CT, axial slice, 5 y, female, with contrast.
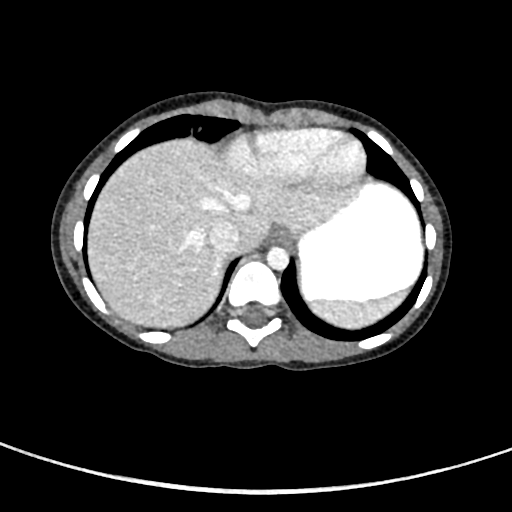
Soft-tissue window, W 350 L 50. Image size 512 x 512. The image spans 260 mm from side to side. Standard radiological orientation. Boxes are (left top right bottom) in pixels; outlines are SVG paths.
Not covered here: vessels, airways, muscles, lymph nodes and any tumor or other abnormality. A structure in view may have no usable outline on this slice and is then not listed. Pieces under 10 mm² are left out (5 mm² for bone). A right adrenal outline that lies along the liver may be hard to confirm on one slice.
Outlined structures:
- Spinal canal: outline M252 307L259 308L265 314V322L259 327H250L245 323L243 319V314L245 310Z
- Right lung: outline M177 116H190L194 119L197 116L203 118H221L234 122L235 126L223 132L216 139L210 141L208 139H203L200 136L204 127L200 123L196 124L192 119L189 123V129L185 134L152 141L130 153L113 168L99 187L101 178L112 161L133 140L155 124Z
- Left lung: outline M291 265L295 275V287L297 293L305 305L310 317L336 330H343L346 332H361L383 322L404 305L417 284H419V287L416 297L408 309L388 327L373 335L358 339H335L333 337L322 335L304 324L286 300L282 292V277L287 268Z; outline M358 134H361L368 138L393 161L401 171V173L407 179L409 187L412 192V198L395 183L383 177L375 175L369 169L368 152L366 150L364 142Z
- Heart: outline M290 128L333 129L355 138L361 144L366 159L361 178L352 186L338 191L300 192L253 185L236 177L224 165L220 153L224 144L233 137Z
- Esophagus: (267 228 291 242)
- Liver: outline M175 140H192L217 149L226 171L256 188L309 195L332 194L355 187L357 190L345 204L300 233L274 221L257 245L230 254L215 297L197 319L174 327L140 325L115 311L96 285L88 252L90 223L98 197L122 165L150 147Z
- Spleen: outline M407 288H409V290L395 307L379 319L359 328L350 329L329 323L316 315L309 308V304L314 301L348 303L370 302L385 298Z
- Stomach: outline M371 181L395 188L415 210L423 256L414 281L398 291L370 300H307L301 289L298 238L347 205L360 188Z
- Bones: (73 221 83 250); (83 175 98 199); (83 278 106 312); (115 129 138 151); (140 332 170 343); outline M275 318H278L280 320V326L276 330L265 335L254 346L250 345L241 334L228 328L227 326L230 320L236 319L250 329H259L266 326Z; outline M250 262H259L263 264L275 277L279 297L275 303L264 304L256 299L249 300L242 305H233L230 302L229 290L231 284L240 268Z; (359 334 390 348); (368 131 392 153); (410 179 423 200); (415 276 432 307); (425 224 435 249)
- Skin surface: outline M194 92H228L272 102L319 100L338 104L377 121L410 151L437 188L451 229V257L445 285L428 319L411 338L378 357L335 367L308 370L270 366L187 367L125 345L82 314L62 286L51 251L52 217L65 183L84 157L127 119L157 102Z